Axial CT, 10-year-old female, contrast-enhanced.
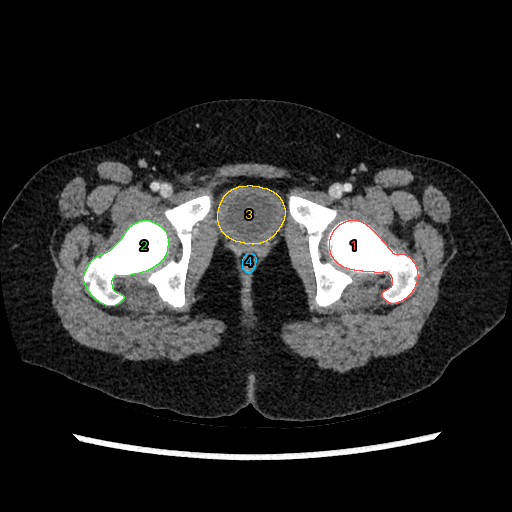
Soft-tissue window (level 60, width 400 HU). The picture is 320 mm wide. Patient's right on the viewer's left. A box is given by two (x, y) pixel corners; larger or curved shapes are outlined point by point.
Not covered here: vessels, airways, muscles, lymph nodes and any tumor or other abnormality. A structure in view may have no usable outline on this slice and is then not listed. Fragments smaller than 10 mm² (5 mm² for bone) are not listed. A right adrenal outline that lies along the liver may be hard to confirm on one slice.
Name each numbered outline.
1: left proximal femur
2: right proximal femur
3: urinary bladder
4: rectum
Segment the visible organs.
The right proximal femur is at outline (140, 220) (150, 220) (166, 231) (167, 252) (158, 264) (146, 271) (130, 275) (116, 275) (111, 281) (112, 287) (124, 298) (115, 305) (105, 305) (96, 300) (87, 290) (83, 281) (84, 272) (93, 258) (108, 251) (129, 226). Urinary bladder: outline (247, 185) (259, 186) (273, 191) (280, 197) (285, 208) (284, 220) (279, 229) (272, 237) (260, 243) (244, 243) (229, 238) (221, 231) (217, 221) (217, 211) (223, 196) (233, 188). Rectum at (242, 253)-(256, 273). Left proximal femur: outline (348, 220) (365, 223) (393, 253) (405, 254) (415, 263) (417, 282) (406, 298) (390, 303) (382, 297) (382, 292) (392, 284) (392, 278) (388, 273) (349, 269) (333, 259) (329, 250) (330, 236) (339, 224). Other bones: outline (204, 195) (209, 197) (210, 207) (204, 217) (198, 220) (188, 232) (191, 234) (191, 250) (184, 283) (185, 301) (183, 305) (175, 307) (161, 298) (156, 287) (148, 281) (148, 278) (171, 261) (178, 263) (182, 258) (183, 246) (181, 240) (178, 232) (167, 218) (166, 211); outline (292, 196) (309, 200) (336, 213) (335, 217) (321, 233) (318, 243) (318, 259) (322, 264) (329, 263) (335, 269) (348, 275) (352, 280) (342, 290) (340, 296) (326, 306) (319, 305) (315, 300) (317, 285) (308, 241) (311, 235) (307, 228) (297, 222) (290, 213) (289, 202). Outer skin contour: outline (239, 98) (279, 100) (307, 106) (392, 146) (449, 164) (481, 191) (510, 231) (510, 297) (502, 316) (424, 390) (382, 407) (318, 421) (271, 419) (251, 408) (224, 417) (198, 418) (120, 401) (33, 365) (21, 354) (1, 297) (0, 240) (1, 218) (28, 181) (45, 165) (66, 154) (117, 140) (198, 104).